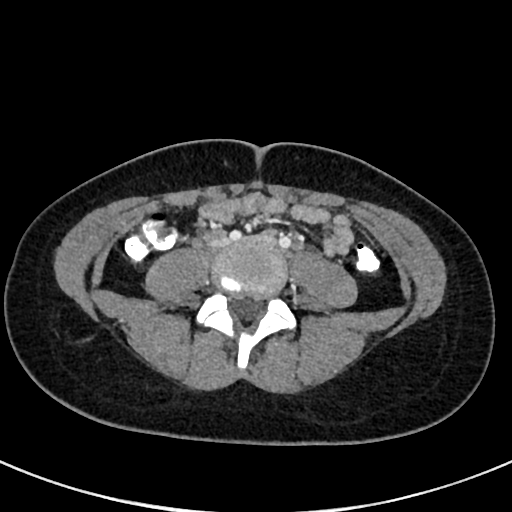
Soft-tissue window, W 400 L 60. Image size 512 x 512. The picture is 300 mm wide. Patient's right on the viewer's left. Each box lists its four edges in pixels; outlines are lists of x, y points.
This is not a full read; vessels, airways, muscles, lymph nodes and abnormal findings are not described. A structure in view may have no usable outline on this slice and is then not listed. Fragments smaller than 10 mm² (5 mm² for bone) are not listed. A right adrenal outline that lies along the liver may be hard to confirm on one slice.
Pediatric CT, axial slice, female, 12 years old, contrast given.
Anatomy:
| Label | Position |
|---|---|
| Large bowel | left=122, top=209, right=179, bottom=265; left=353, top=240, right=381, bottom=274 |
| Small bowel | outline (251, 191) (263, 192) (288, 204) (322, 206) (327, 208) (332, 216) (341, 213) (346, 215) (352, 221) (353, 243) (349, 247) (349, 252) (345, 255) (326, 256) (322, 248) (322, 224) (299, 221) (285, 212) (260, 211) (245, 216) (235, 215) (235, 223) (232, 224) (219, 223) (202, 217) (197, 212) (199, 206) (206, 202) (230, 198) |
| Bone | left=197, top=294, right=233, bottom=335; left=221, top=276, right=241, bottom=290; outline (275, 299) (281, 300) (287, 306) (295, 320) (295, 325) (291, 328) (287, 327) (279, 329) (264, 336) (250, 349) (247, 364) (245, 367) (239, 367) (238, 349) (240, 336) (243, 333) (252, 336) (256, 332) (260, 321) (268, 311) (268, 305) (270, 301) |
| Body surface (skin) | outline (210, 138) (255, 144) (301, 142) (350, 154) (420, 193) (462, 227) (476, 246) (487, 271) (494, 302) (495, 332) (485, 373) (471, 396) (455, 412) (416, 433) (370, 443) (215, 443) (127, 431) (98, 423) (53, 399) (28, 375) (12, 349) (1, 320) (1, 289) (20, 239) (31, 222) (72, 188) (127, 160) (171, 144) |